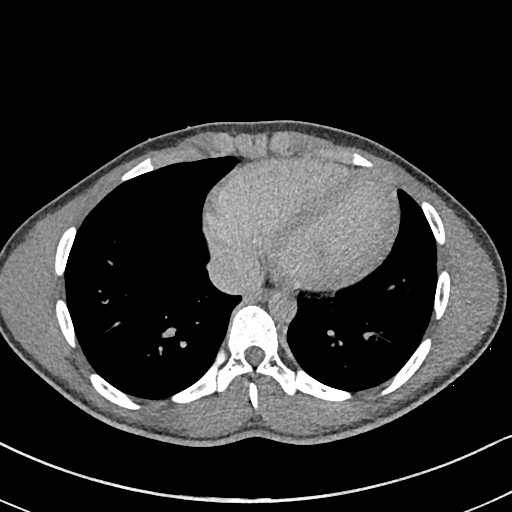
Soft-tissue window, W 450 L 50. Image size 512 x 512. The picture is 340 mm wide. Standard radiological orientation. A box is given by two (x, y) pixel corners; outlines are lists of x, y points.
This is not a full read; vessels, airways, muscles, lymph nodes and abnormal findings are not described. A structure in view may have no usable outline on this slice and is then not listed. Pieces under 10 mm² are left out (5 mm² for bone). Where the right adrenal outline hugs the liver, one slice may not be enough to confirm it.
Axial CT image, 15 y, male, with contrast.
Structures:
[{"structure": "right lung", "location": ["outline (226, 156) (231, 158) (231, 168) (209, 189) (201, 208) (201, 233) (209, 257) (205, 264) (207, 277) (219, 291) (231, 297) (231, 312) (223, 339) (207, 370) (184, 389) (156, 399) (127, 393) (107, 381) (91, 365) (74, 329) (66, 299) (64, 274) (76, 233) (94, 208) (127, 180) (172, 164) with a hole (170, 326) (176, 329) (176, 334) (172, 338) (162, 338) (161, 333) with a hole (181, 339) (188, 343) (184, 348) (179, 346)"]},
{"structure": "heart", "location": ["outline (278, 157) (339, 164) (374, 175) (394, 188) (398, 199) (397, 232) (388, 253) (373, 269) (347, 285) (327, 290) (268, 284) (243, 293) (229, 293) (214, 284) (210, 277) (211, 256) (202, 218) (210, 191) (233, 172) (254, 162)"]},
{"structure": "vertebral canal", "location": ["(245, 346)-(263, 364)"]},
{"structure": "esophagus", "location": ["(252, 287)-(273, 302)"]},
{"structure": "left lung", "location": ["outline (399, 191) (408, 195) (421, 209) (435, 241) (435, 292) (427, 326) (409, 358) (384, 381) (350, 391) (327, 385) (304, 370) (288, 344) (288, 328) (298, 312) (298, 301) (300, 298) (323, 298) (331, 304) (333, 298) (361, 284) (384, 263) (400, 232) (402, 210) with a hole (328, 328) (336, 333) (334, 339) (325, 333) with a hole (370, 330) (382, 331) (382, 336) (377, 341) (372, 336) (366, 342) (361, 333)"]},
{"structure": "bone", "location": ["outline (72, 227) (75, 229) (73, 241) (69, 249) (63, 271) (60, 274) (58, 274) (55, 270) (55, 255) (57, 246) (63, 234)", "outline (60, 300) (65, 304) (73, 326) (73, 346) (68, 343) (62, 333) (57, 319) (56, 304)", "outline (93, 374) (99, 376) (111, 386) (124, 394) (133, 403) (137, 405) (138, 408) (126, 408) (104, 397) (96, 390) (92, 384) (90, 377)", "outline (148, 158) (152, 166) (151, 170) (140, 173) (127, 179) (122, 179) (124, 174)", "outline (249, 305) (259, 307) (273, 321) (277, 336) (277, 355) (295, 377) (302, 371) (318, 382) (350, 396) (341, 401) (331, 401) (297, 388) (292, 394) (287, 393) (271, 375) (257, 371) (265, 352) (258, 345) (250, 345) (243, 352) (244, 359) (251, 367) (250, 371) (233, 377) (222, 391) (216, 388) (211, 393) (189, 402) (174, 401) (173, 396) (197, 382) (216, 363) (219, 354) (222, 353) (224, 359) (216, 367) (217, 371) (227, 364) (231, 357) (228, 341) (233, 319) (242, 308)", "(249, 383)-(257, 407)", "(353, 154)-(371, 166)", "outline (427, 339) (430, 341) (430, 348) (418, 368) (400, 386) (388, 393) (382, 393) (392, 383) (396, 375) (420, 345)", "outline (424, 202) (429, 204) (437, 212) (441, 220) (444, 228) (444, 241) (442, 243) (440, 243) (436, 239) (424, 213) (422, 208) (422, 204)", "(434, 272)-(450, 318)"]},
{"structure": "body surface (skin)", "location": ["outline (265, 120) (311, 122) (363, 136) (405, 159) (459, 202) (490, 237) (505, 273) (507, 302) (494, 336) (459, 376) (415, 408) (369, 431) (328, 443) (296, 445) (251, 437) (210, 447) (189, 447) (136, 435) (104, 423) (51, 386) (1, 338) (1, 245) (40, 208) (141, 142) (210, 122)"]}]